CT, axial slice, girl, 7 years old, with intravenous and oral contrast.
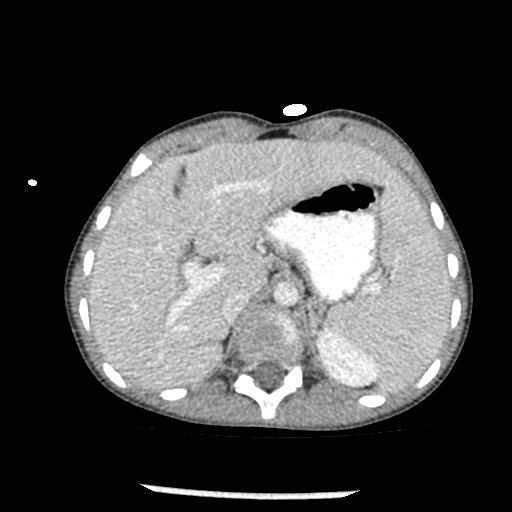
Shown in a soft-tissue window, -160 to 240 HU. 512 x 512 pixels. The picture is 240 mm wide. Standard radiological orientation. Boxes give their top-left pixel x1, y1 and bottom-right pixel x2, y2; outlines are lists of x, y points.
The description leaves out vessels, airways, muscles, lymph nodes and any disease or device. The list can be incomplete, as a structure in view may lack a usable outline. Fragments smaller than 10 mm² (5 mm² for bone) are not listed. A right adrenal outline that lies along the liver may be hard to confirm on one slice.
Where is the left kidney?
Outline [321, 328, 331, 328, 338, 331, 376, 364, 377, 375, 370, 385, 350, 386, 330, 376, 317, 350, 317, 337]; 5.2 cm².
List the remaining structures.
- Spinal canal: outline [266, 358, 279, 360, 285, 365, 285, 371, 279, 380, 273, 385, 264, 384, 255, 373, 255, 365, 257, 361]
- Liver: outline [284, 139, 351, 142, 380, 154, 402, 173, 421, 200, 427, 216, 398, 192, 359, 178, 331, 181, 266, 212, 257, 224, 254, 245, 267, 267, 267, 278, 218, 342, 221, 360, 217, 369, 203, 381, 191, 385, 155, 389, 136, 386, 99, 349, 88, 303, 94, 259, 121, 200, 145, 172, 169, 158, 211, 144]; 87.3 cm²
- Spleen: outline [386, 191, 409, 202, 436, 232, 450, 286, 448, 324, 437, 353, 412, 383, 392, 393, 375, 390, 380, 379, 379, 364, 331, 322, 331, 315, 337, 307, 373, 298, 390, 281, 390, 269, 381, 255, 384, 228, 381, 210]; 28.3 cm²
- Stomach: outline [350, 181, 371, 184, 382, 194, 378, 205, 377, 265, 351, 297, 337, 303, 325, 303, 310, 290, 303, 274, 292, 262, 266, 245, 260, 234, 260, 224, 282, 208, 330, 186]; 22.0 cm²
- Left adrenal gland: x1=307 y1=302 x2=328 y2=340
- Bones: x1=79 y1=298 x2=89 y2=329; x1=83 y1=250 x2=93 y2=274; x1=96 y1=206 x2=110 y2=229; x1=103 y1=363 x2=125 y2=387; x1=131 y1=154 x2=151 y2=176; x1=160 y1=388 x2=186 y2=400; outline [298, 368, 301, 371, 301, 384, 294, 391, 286, 394, 278, 402, 274, 411, 274, 415, 270, 418, 264, 418, 262, 416, 262, 410, 258, 402, 251, 396, 236, 391, 236, 387, 234, 385, 243, 373, 252, 379, 252, 382, 256, 387, 267, 394, 271, 394, 284, 384, 284, 378, 289, 373, 294, 372]; x1=254 y1=336 x2=273 y2=347; x1=359 y1=395 x2=384 y2=407; x1=417 y1=359 x2=440 y2=387; x1=431 y1=202 x2=443 y2=228; x1=447 y1=254 x2=458 y2=277; x1=451 y1=299 x2=460 y2=327
- Skin surface: outline [324, 110, 360, 112, 381, 121, 397, 133, 419, 160, 457, 231, 471, 274, 472, 307, 464, 343, 445, 378, 423, 400, 394, 417, 337, 431, 197, 425, 145, 410, 107, 389, 91, 372, 78, 349, 66, 312, 64, 285, 68, 261, 84, 224, 127, 161, 155, 135, 203, 114, 236, 111, 271, 123, 290, 123]